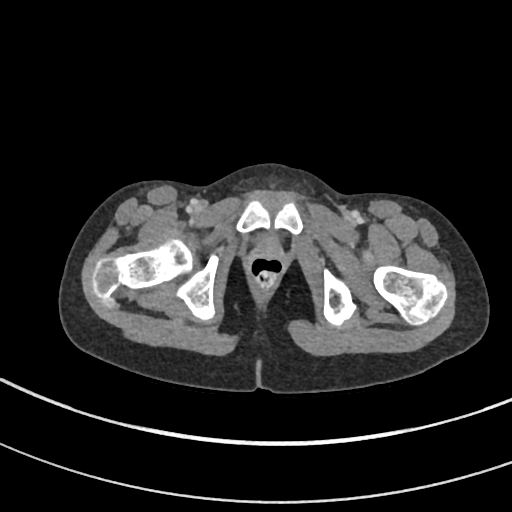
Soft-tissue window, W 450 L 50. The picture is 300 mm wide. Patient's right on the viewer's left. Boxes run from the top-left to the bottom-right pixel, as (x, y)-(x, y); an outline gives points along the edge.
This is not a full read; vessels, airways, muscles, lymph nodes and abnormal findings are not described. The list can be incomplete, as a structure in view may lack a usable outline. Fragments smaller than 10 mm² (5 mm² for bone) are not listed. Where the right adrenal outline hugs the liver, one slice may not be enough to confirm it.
Axial CT image, female, 9 years old, contrast given.
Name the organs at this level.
Right proximal femur, rectum and left proximal femur.
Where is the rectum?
At (248, 254)-(283, 291).
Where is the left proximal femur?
Outline (379, 266) (398, 266) (409, 271) (434, 274) (444, 283) (447, 290) (446, 301) (438, 314) (421, 325) (409, 324) (395, 306) (376, 289) (373, 273).
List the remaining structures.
- Right proximal femur: outline (168, 239) (180, 239) (186, 244) (192, 257) (192, 267) (189, 272) (169, 281) (146, 287) (130, 288) (121, 284) (110, 296) (114, 303) (111, 306) (105, 305) (98, 299) (92, 286) (92, 273) (98, 261) (107, 257) (147, 250)
- Other bones: outline (213, 255) (218, 258) (212, 292) (214, 313) (210, 318) (202, 319) (193, 314) (184, 300) (177, 295) (177, 293) (184, 284) (206, 266) (210, 257); (236, 201)-(269, 232); (274, 203)-(302, 234); (323, 269)-(355, 325)
- Skin surface: outline (255, 164) (282, 164) (298, 168) (348, 194) (400, 194) (435, 208) (462, 236) (483, 276) (489, 318) (482, 336) (460, 355) (413, 377) (331, 393) (230, 392) (185, 387) (126, 371) (78, 348) (62, 326) (58, 296) (70, 249) (97, 207) (119, 189) (137, 182) (170, 180) (201, 185)